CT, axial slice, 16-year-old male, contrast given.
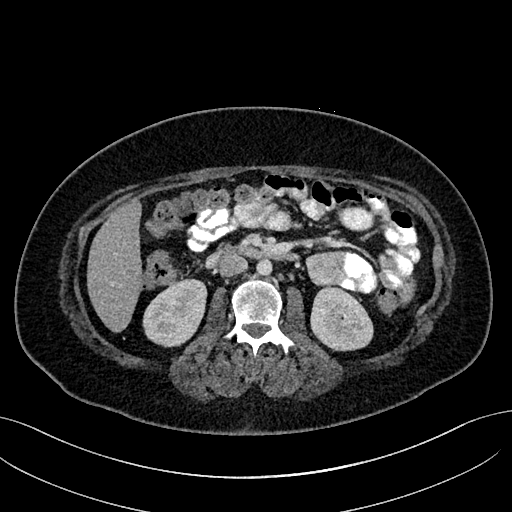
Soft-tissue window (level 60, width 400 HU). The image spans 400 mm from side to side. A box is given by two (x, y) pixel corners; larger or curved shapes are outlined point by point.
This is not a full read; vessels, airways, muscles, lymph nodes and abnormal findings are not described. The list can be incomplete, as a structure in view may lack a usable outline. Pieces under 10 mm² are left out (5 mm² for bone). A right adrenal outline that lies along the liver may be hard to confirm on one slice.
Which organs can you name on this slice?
Spinal canal, liver, spleen, duodenum, small intestine, large intestine, right kidney and left kidney.
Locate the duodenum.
Outline (229, 243) (241, 247) (250, 246) (263, 252) (272, 252) (283, 255) (291, 253) (299, 257) (294, 260) (280, 260) (270, 257) (253, 258) (237, 252) (227, 252) (219, 255) (215, 267) (210, 269) (207, 268) (205, 265) (207, 257).
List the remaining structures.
Spinal canal: (248, 324)-(263, 337)
Liver: outline (133, 201) (140, 203) (140, 287) (127, 326) (119, 332) (113, 332) (102, 321) (90, 300) (87, 284) (88, 257) (92, 242) (103, 224) (120, 208)
Spleen: (399, 277)-(416, 307)
Small intestine: outline (253, 201) (263, 205) (274, 202) (294, 220) (303, 222) (304, 227) (286, 230) (270, 230) (263, 227) (240, 228) (212, 241) (202, 251) (193, 252) (189, 249) (186, 244) (183, 215) (206, 209) (232, 209) (236, 204) (246, 205); outline (269, 173) (301, 177) (310, 182) (321, 179) (333, 186) (367, 188) (383, 195) (391, 209) (410, 212) (420, 256) (408, 278) (401, 286) (380, 284) (369, 294) (339, 285) (314, 284) (306, 266) (308, 256) (350, 250) (379, 272) (378, 254) (397, 246) (388, 242) (381, 232) (378, 215) (371, 228) (360, 232) (346, 229) (334, 210) (317, 221) (313, 220) (300, 209) (295, 199) (285, 194) (277, 197) (263, 183)
Large intestine: (141, 248)-(176, 290); outline (214, 185) (223, 186) (229, 193) (229, 201) (224, 207) (199, 208) (183, 213) (180, 216) (184, 226) (183, 228) (181, 230) (170, 229) (162, 239) (154, 238) (144, 226) (145, 221) (151, 216) (159, 201) (178, 196) (183, 191) (194, 192) (200, 188) (208, 191); (234, 184)-(273, 203); (375, 285)-(399, 314)
Right kidney: outline (186, 278) (198, 280) (205, 286) (205, 308) (201, 320) (193, 334) (182, 344) (164, 346) (155, 343) (144, 331) (144, 312) (159, 294)
Left kidney: outline (327, 287) (339, 288) (347, 292) (366, 312) (372, 324) (372, 337) (365, 346) (345, 351) (337, 350) (327, 346) (313, 333) (310, 317) (314, 299) (319, 290)
Skeleton: outline (251, 281) (266, 282) (272, 285) (279, 294) (281, 307) (277, 326) (292, 342) (287, 347) (287, 351) (284, 350) (280, 343) (275, 344) (268, 341) (262, 343) (254, 354) (252, 346) (247, 342) (239, 342) (235, 333) (227, 337) (236, 324) (232, 303) (234, 292) (242, 284) with a hole (252, 321) (268, 324) (271, 326) (271, 329) (261, 337) (253, 338) (241, 328) (242, 324)
Outer skin contour: outline (235, 106) (303, 108) (368, 124) (412, 146) (451, 181) (475, 219) (491, 275) (493, 301) (489, 330) (479, 354) (470, 365) (416, 399) (354, 423) (291, 435) (201, 435) (146, 425) (114, 411) (87, 405) (69, 395) (26, 354) (14, 319) (18, 268) (38, 215) (62, 181) (85, 160) (137, 130) (190, 112)